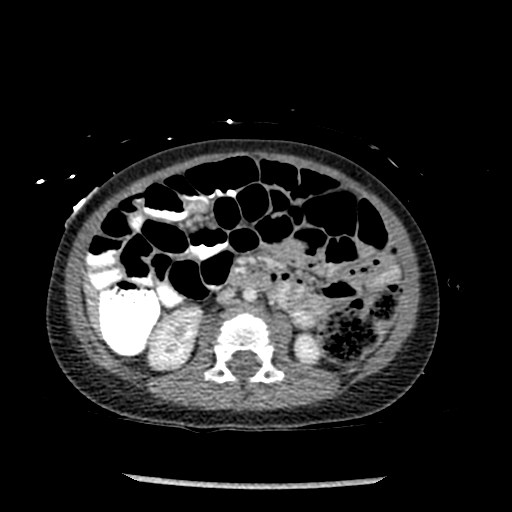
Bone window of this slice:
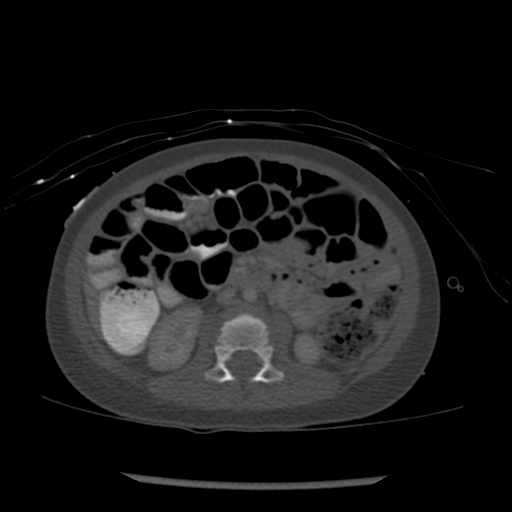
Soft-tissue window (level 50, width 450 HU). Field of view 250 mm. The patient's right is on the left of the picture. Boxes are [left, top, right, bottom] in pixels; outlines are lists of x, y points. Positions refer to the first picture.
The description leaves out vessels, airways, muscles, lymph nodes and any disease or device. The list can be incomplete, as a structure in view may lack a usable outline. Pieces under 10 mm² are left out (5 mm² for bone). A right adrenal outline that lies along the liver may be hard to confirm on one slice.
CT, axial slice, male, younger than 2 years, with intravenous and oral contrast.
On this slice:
The spinal canal is at [229, 350, 258, 377]. Liver: outline 82,270 95,293 96,320 101,338 99,338 95,333 88,317 86,307 86,295 82,283. The duodenum is at [232, 268, 267, 287]. Small intestine at outline 235,153 307,166 345,182 368,197 380,210 395,242 402,278 389,279 376,291 350,297 330,307 318,316 311,329 295,326 290,316 268,297 269,257 263,251 238,255 225,284 208,298 183,303 170,310 162,306 155,288 148,283 120,278 98,290 94,288 86,272 86,250 93,233 113,205 170,174. The large intestine is at outline 122,279 151,286 161,307 161,314 151,328 146,347 134,356 121,355 110,348 102,336 98,318 98,291; outline 392,280 403,284 403,294 395,321 384,340 368,357 353,367 340,368 327,362 315,332 321,315 348,300 376,293. Right kidney: outline 191,302 197,304 202,309 203,314 189,358 184,364 170,371 150,369 147,363 147,354 154,328 169,313. Left kidney: [294, 333, 320, 365]. Bones at outline 243,313 261,319 266,325 268,344 273,348 269,361 276,370 283,373 280,380 267,383 250,380 263,364 258,355 251,349 237,349 224,362 235,378 233,381 220,383 205,378 205,372 211,370 217,362 214,347 219,343 217,340 221,333 220,328 227,320. Skin surface: outline 228,138 300,142 339,154 377,178 417,224 437,276 437,333 429,359 418,378 384,409 358,419 294,430 171,427 125,419 100,407 84,396 62,371 48,338 46,304 56,251 75,206 110,177 145,157 182,144.